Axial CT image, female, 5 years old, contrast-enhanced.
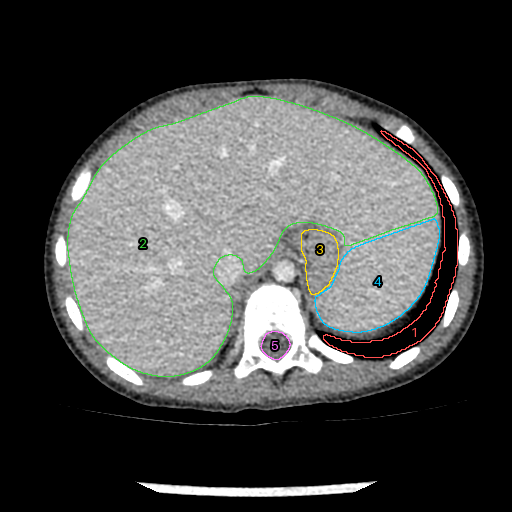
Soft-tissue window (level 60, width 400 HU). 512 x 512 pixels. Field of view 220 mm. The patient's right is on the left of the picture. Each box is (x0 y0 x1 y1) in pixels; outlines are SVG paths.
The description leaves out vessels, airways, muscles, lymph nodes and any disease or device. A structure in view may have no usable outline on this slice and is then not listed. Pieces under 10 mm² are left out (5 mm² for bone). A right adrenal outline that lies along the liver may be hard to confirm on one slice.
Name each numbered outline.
1: left lung
2: liver
3: stomach
4: spleen
5: spinal canal
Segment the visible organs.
- Spinal canal: (260 331 290 359)
- Left lung: outline M381 130L412 148L436 176L455 217L457 265L443 312L435 326L420 341L390 355L364 357L329 345L323 339V335L352 342H369L399 332L415 320L430 301L436 285L434 282L438 277L442 252L445 249L442 206L434 184L426 170L387 139Z
- Esophagus: (286 232 300 245)
- Liver: outline M247 96L270 97L299 104L342 120L376 138L421 172L435 197L437 213L351 245H344L343 235L330 227L311 222L293 223L282 232L266 261L249 273L244 271L242 261L235 255L221 257L213 274L231 298L232 316L217 352L204 365L184 374L157 376L142 373L108 353L86 325L74 291L67 250L72 213L100 166L129 141L152 128Z
- Spleen: outline M433 218L439 228L437 248L425 286L407 310L383 326L361 332L334 329L322 322L316 311L315 296L331 285L347 251Z
- Stomach: (301 229 338 294)
- Skeleton: (55 237 66 265); (65 297 82 329); (71 171 90 200); (107 357 142 384); (183 371 211 385); outline M271 284L288 289L298 301L299 313L305 327V346L322 365L315 373L299 365H293L281 373L258 367L238 378L234 371L244 352L243 327L247 300L258 288Z with a hole M273 328L285 332L293 342L290 350L278 362L267 357L258 347L259 338Z; (308 335 352 363); (390 347 419 369); (396 125 414 142); (442 176 459 205); (443 290 458 326); (458 234 469 265)
- Outer skin contour: outline M278 78L327 82L382 102L416 123L448 157L469 192L481 233V289L471 322L453 350L425 374L398 387L352 401L240 413L163 409L132 401L107 387L82 365L54 321L46 294L44 250L58 192L77 159L94 139L141 102L193 84Z